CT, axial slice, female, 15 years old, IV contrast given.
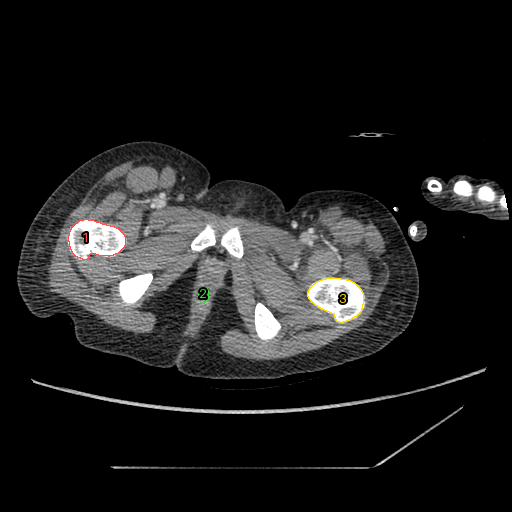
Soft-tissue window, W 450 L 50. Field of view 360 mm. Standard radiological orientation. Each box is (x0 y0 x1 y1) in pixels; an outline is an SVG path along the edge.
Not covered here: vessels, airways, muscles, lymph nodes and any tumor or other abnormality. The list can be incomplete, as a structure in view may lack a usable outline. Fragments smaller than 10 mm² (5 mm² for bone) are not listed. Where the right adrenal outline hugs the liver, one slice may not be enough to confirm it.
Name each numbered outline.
1: right proximal femur
2: rectum
3: left proximal femur
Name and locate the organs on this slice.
The rectum is at (198 287 209 303). Right proximal femur at (68 219 125 259). The left proximal femur is at (307 278 363 322). Other bones at (119 273 152 304); (191 225 215 250); (221 228 243 258); (254 303 280 340); (410 227 416 236); (428 181 441 191); (454 181 471 195); (478 186 494 201); (500 197 504 206). Skin surface at outline M133 142H155L176 148L197 160L215 180L258 184L287 204L311 192L324 190L358 192L377 200L396 220L415 262L418 293L410 321L395 338L371 355L322 371L272 380L200 379L168 366L152 367L86 347L65 318L37 315L27 306L18 287L20 253L37 213L76 169L111 148Z; (406 219 428 242); outline M455 176L482 178L495 183L501 190L505 200L506 210L504 215L501 217H487L469 211L443 209L427 199L424 194V184L427 180L431 178H452Z.